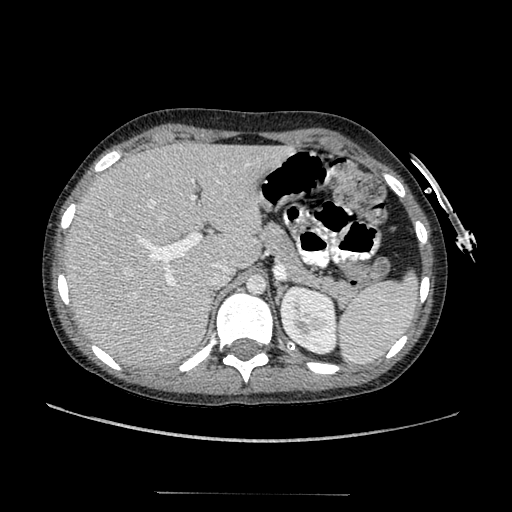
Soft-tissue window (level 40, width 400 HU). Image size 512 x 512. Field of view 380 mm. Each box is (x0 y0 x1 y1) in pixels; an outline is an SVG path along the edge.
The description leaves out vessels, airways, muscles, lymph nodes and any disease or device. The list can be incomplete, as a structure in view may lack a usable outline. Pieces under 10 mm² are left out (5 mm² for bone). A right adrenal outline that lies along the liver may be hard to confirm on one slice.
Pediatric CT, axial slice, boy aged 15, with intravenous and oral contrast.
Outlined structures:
Spinal canal: (229 338 259 360). Liver at outline M174 143L295 146L257 181L255 199L261 228L255 237L262 243L261 251L253 262L215 292L209 307L207 329L198 347L168 369L137 370L102 350L77 324L66 284L64 238L78 200L100 174L140 152Z; 191.3 cm². Spleen: outline M409 269L417 284V297L411 320L404 333L382 355L371 361L356 364L345 360L338 340L339 320L345 309L365 289L381 282L401 281Z; 26.9 cm². The stomach is at outline M302 149L316 151L327 161L328 175L322 189L314 195L287 203L273 212H266L261 207L258 198V189L263 177L289 155Z; 16.4 cm². Pancreas: outline M270 220L284 229L301 263L311 274L333 283L342 280L350 286L359 289L342 310L339 309L336 300L331 295L288 279L286 269L282 262L266 247L259 237L260 232Z; 12.5 cm². Small intestine: outline M327 198L366 226H371L375 221L374 207L380 202L385 203L384 233L371 257L331 261L324 268L310 267L303 261L284 221V210L292 204L316 205Z; 27.1 cm². Large intestine: outline M340 157L348 158L354 161L365 172L377 175L385 186V196L383 199L376 201L369 210L373 216L369 223L362 220L348 206L333 195L334 184L330 163L332 160Z; (337 256 390 287); 18.4 cm². Left adrenal gland at (273 281 287 305). Left kidney: outline M293 286L304 287L322 294L332 302L335 312L336 341L329 352H313L294 341L285 332L281 322L280 308L286 291Z; 16.5 cm². Bones: (57 275 68 303); outline M72 204L75 207L72 219L67 227H62L61 222L64 212Z; outline M92 346H96L107 354L119 366V369H115L102 361L94 353Z; outline M111 152H116L119 155V157L106 168L97 171L95 169L96 164L104 156Z; outline M213 338L215 342L211 346L209 353L206 357L191 369L187 371H182L180 369V366L201 349L208 345Z; (217 294 272 347); outline M259 353L265 354L268 360L263 365H257L253 367L251 369L247 381L244 380L237 368L232 365L225 364L223 362V359L228 355H233L243 362L251 359Z; (308 362 338 374); outline M386 174L395 178L402 185L404 189V194L402 196L397 194L386 181Z; outline M403 336L406 337V341L402 347L392 356L386 357L392 346Z; (415 221 427 242); (420 277 429 301). The skin surface is at outline M172 108L238 112L305 110L341 116L377 137L440 200L447 251L443 305L425 347L392 383L366 395L321 403L198 407L155 401L118 389L83 368L68 354L50 321L42 282L44 240L54 205L78 167L107 136L139 116Z.